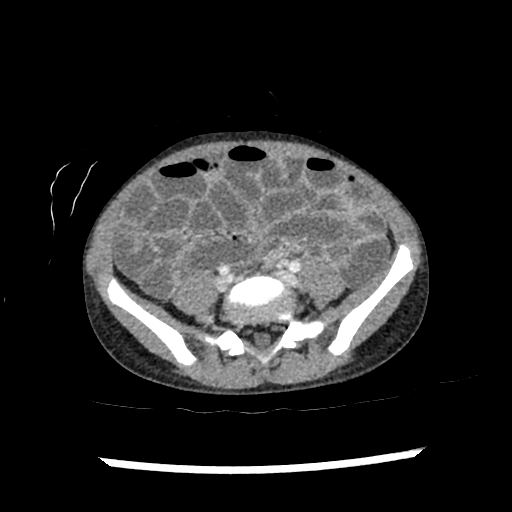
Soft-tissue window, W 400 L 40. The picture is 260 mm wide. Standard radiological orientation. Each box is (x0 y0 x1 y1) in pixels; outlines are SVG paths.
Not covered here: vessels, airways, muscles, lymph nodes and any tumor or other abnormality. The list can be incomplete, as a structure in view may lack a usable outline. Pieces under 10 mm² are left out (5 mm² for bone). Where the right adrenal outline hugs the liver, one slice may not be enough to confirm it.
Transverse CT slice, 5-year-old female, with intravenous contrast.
Outlined structures:
[{"structure": "small intestine", "location": ["outline M235 145L324 157L349 171L366 188L385 221L390 239L387 266L365 287L354 290L344 283L331 263L308 256L306 247L298 239L289 238L266 249L255 266L233 268L223 263L207 276L185 279L169 299H158L145 292L117 268L112 255L116 222L127 196L162 166Z"], "area": "75.4 cm²"},
{"structure": "large intestine", "location": ["outline M289 240H295L300 245L303 246L304 249L298 253L283 259L273 269L264 268L261 265L262 257L275 245Z"], "area": "1.8 cm²"},
{"structure": "bones", "location": ["outline M113 279L141 308L174 329L181 336L186 348L195 358L192 363L186 365L179 362L171 350L150 328L134 315L111 301L107 290Z", "outline M227 331L233 332L241 340L244 348L242 353L231 355L228 349H222L216 343H211L206 340L207 337L216 339Z", "(229 276 282 305)", "outline M291 321L300 322L302 324L320 322L323 324V327L321 331L315 336L305 337L301 340H297L295 342L294 347L282 346L274 351Z", "outline M402 245L409 250L412 268L389 289L365 317L352 336L347 348L339 354H334L329 350V347L336 338L342 320L379 287L388 274L398 250Z"]},
{"structure": "skin surface", "location": ["outline M254 131L289 133L317 142L363 168L400 200L419 228L427 255L428 295L421 322L405 346L382 365L361 377L335 385L286 393L226 396L182 391L144 379L110 356L90 324L82 272L84 248L90 230L104 205L123 183L171 146L206 133Z"]}]